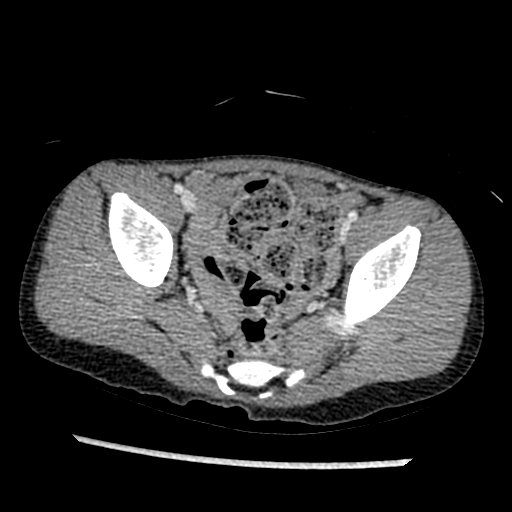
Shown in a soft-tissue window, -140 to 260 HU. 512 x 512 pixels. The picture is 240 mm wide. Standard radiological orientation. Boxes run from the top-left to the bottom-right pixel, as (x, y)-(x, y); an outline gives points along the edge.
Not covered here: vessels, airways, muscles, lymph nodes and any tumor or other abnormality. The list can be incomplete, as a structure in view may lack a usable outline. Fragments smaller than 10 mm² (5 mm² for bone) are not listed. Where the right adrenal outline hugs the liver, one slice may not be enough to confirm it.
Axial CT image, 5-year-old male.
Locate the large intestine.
Outline (194, 170) (219, 175) (248, 171) (283, 173) (319, 184) (344, 184) (365, 196) (364, 202) (344, 217) (336, 235) (340, 264) (333, 303) (319, 313) (299, 318) (290, 327) (285, 337) (287, 359) (284, 362) (246, 357) (234, 342) (235, 317) (201, 264) (202, 253) (227, 211) (197, 197) (188, 189) (187, 179).
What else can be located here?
Bones: outline (116, 192) (126, 194) (160, 221) (170, 233) (172, 258) (159, 285) (148, 287) (137, 282) (127, 274) (117, 258) (109, 233) (111, 197); outline (205, 364) (211, 367) (215, 375) (222, 376) (227, 380) (226, 385) (233, 392) (232, 394) (224, 393) (218, 386) (217, 381) (214, 377) (210, 375) (206, 376) (202, 373) (202, 367); (228, 361)-(283, 385); (260, 392)-(271, 397); (286, 370)-(304, 386); outline (408, 225) (417, 228) (420, 233) (416, 261) (410, 276) (395, 296) (375, 314) (359, 322) (349, 317) (345, 301) (354, 266) (368, 251)
Skin surface: outline (228, 154) (307, 160) (418, 192) (443, 206) (471, 248) (483, 291) (481, 343) (466, 373) (447, 390) (423, 401) (346, 423) (311, 426) (259, 421) (234, 409) (214, 405) (173, 403) (107, 385) (37, 354) (22, 332) (19, 291) (32, 240) (57, 194) (82, 171) (111, 158) (169, 159)